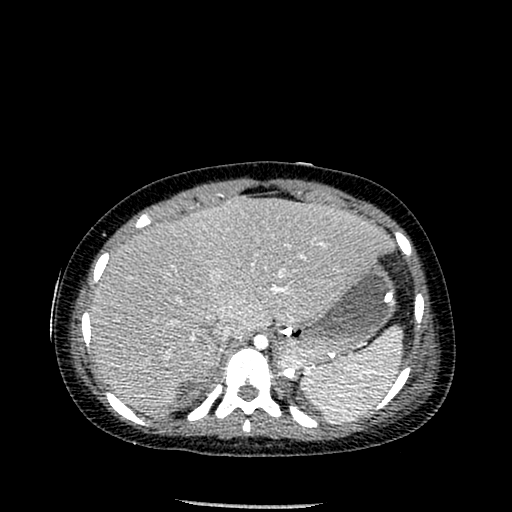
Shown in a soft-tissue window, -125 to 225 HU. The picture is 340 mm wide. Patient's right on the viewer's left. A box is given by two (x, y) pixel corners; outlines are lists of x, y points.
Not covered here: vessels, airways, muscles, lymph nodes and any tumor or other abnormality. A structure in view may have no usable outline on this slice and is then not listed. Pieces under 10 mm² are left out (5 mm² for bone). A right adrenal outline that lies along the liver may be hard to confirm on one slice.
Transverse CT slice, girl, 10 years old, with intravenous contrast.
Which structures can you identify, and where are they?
Spinal canal: (238, 385)-(258, 400)
Liver: outline (241, 198) (271, 198) (337, 208) (373, 225) (395, 249) (378, 256) (307, 319) (278, 323) (243, 338) (232, 337) (221, 350) (208, 377) (184, 383) (177, 389) (174, 407) (168, 416) (162, 419) (149, 416) (115, 392) (99, 367) (92, 337) (91, 308) (100, 280) (117, 250) (132, 238) (160, 224)
Spleen: outline (397, 324) (401, 326) (402, 352) (388, 390) (367, 412) (343, 423) (327, 423) (303, 393) (300, 386) (302, 373) (308, 367) (326, 364) (362, 350) (385, 330)
Stomach: outline (373, 265) (385, 271) (395, 289) (395, 307) (388, 321) (359, 345) (289, 371) (280, 371) (273, 356) (277, 332) (313, 318)
Skeleton: (81, 313)-(90, 343); outline (104, 254) (107, 254) (108, 256) (107, 263) (99, 279) (95, 280) (93, 273) (95, 265) (99, 258); outline (110, 393) (113, 394) (131, 410) (134, 415) (142, 421) (142, 423) (136, 423) (117, 412) (108, 401) (107, 395); (136, 214)-(149, 227); outline (218, 385) (221, 386) (221, 391) (211, 403) (207, 413) (199, 419) (191, 420) (188, 416) (204, 402) (208, 395); outline (247, 348) (259, 352) (265, 358) (268, 370) (271, 373) (269, 395) (279, 407) (280, 414) (273, 416) (260, 407) (255, 408) (251, 413) (245, 413) (241, 408) (236, 407) (224, 417) (218, 417) (216, 411) (227, 389) (225, 368) (234, 354) with a hole (246, 378) (259, 390) (259, 394) (251, 401) (245, 401) (236, 395) (238, 388) (244, 383); (242, 420)-(250, 431); outline (293, 407) (295, 407) (314, 420) (316, 423) (315, 425) (312, 427) (306, 427) (297, 422) (294, 419) (293, 414) (291, 412) (291, 408); outline (406, 368) (409, 369) (409, 372) (403, 385) (390, 400) (383, 406) (378, 407) (378, 404) (387, 395) (387, 393) (395, 383) (400, 373); (396, 233)-(411, 254); (415, 294)-(424, 321)
Outer skin contour: outline (262, 160) (304, 162) (361, 176) (386, 188) (415, 216) (435, 252) (451, 306) (455, 366) (445, 399) (423, 425) (400, 439) (368, 449) (331, 455) (201, 455) (147, 449) (106, 433) (89, 421) (73, 401) (60, 374) (54, 350) (54, 299) (74, 249) (108, 210) (153, 181) (197, 168)